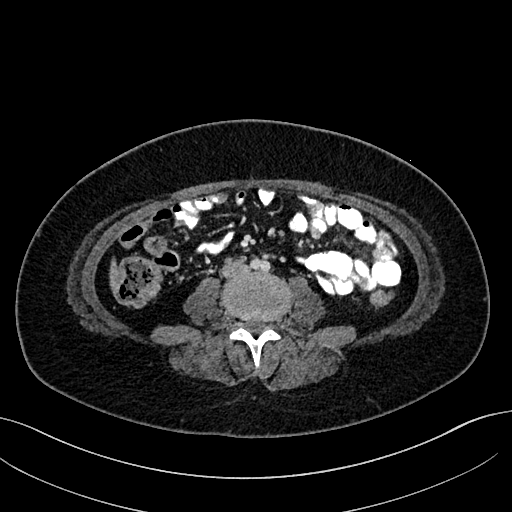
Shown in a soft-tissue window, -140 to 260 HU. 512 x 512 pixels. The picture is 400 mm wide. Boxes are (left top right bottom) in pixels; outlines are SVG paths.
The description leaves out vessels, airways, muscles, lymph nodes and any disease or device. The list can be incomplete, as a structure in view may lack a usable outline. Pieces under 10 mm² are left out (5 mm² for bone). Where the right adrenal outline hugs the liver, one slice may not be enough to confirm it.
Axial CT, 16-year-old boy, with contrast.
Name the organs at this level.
Liver, large bowel and small bowel.
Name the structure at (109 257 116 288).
Liver.
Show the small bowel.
Outline M217 192H226L228 194L226 201L223 203H215L209 210H202L200 212V218L193 229L190 230L185 225L174 227L173 219L159 221L151 225L132 247L128 249L119 243L118 238L121 234L139 222L146 220L163 207L170 206L176 202Z; outline M157 234L165 237L166 246L169 249L173 250L179 258V267L173 272L163 269L154 262L152 256L143 247L142 244L145 238Z; outline M229 231H233V237L228 245L216 255L211 253L198 254L195 252L196 248L202 242H218Z; (234 189 246 207); (258 188 276 205); outline M298 194L324 204H350L363 217H369L378 232L385 229L397 250L393 260L401 270L398 284H377L372 291H365L355 283L347 294L326 292L314 273L298 262L295 255L307 258L316 252L337 250L352 258L359 257L371 266L375 260L372 250L376 246L356 238L353 229L339 222L327 228L318 239L311 237L308 231L291 230L288 222L297 211L300 210L308 220L311 219L305 203L296 196Z; area 58.3 cm².
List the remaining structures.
- Large bowel: (113 256 162 309); (369 288 395 307); area 14.3 cm²
- Bone: outline M240 328L247 331L255 340L268 329L273 330L279 336L278 339H269L263 344L260 351L259 364L257 366L254 362L252 352L249 346L242 339L230 338V334Z
- Body surface (skin): outline M246 118L302 124L368 142L420 170L453 201L475 239L489 289V320L483 342L471 364L454 381L408 407L360 425L300 437L239 439L218 434L184 435L129 423L70 400L47 387L32 372L22 352L16 327V288L26 251L52 207L87 174L149 140L191 126Z